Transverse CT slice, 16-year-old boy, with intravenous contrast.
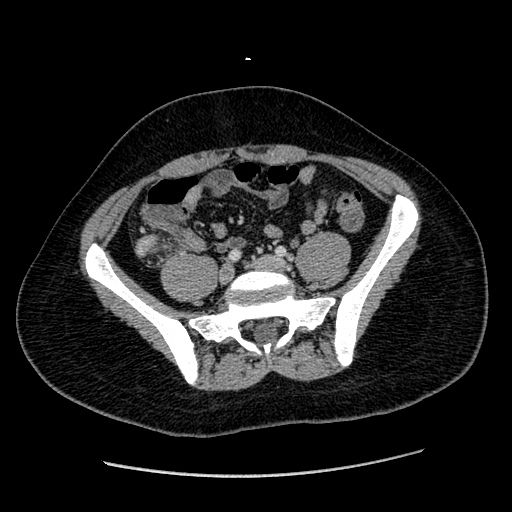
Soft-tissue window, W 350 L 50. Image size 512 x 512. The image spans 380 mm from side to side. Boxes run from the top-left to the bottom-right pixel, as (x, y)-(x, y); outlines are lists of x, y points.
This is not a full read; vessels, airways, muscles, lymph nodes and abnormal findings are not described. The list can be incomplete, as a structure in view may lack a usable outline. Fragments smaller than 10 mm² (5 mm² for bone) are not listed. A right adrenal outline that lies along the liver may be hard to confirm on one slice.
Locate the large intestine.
At (142, 174)-(202, 226); (334, 190)-(364, 232); 18.7 cm².
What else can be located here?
- Small intestine: outline (240, 160) (254, 160) (266, 165) (277, 163) (302, 165) (308, 162) (312, 164) (326, 204) (323, 221) (316, 230) (306, 235) (301, 229) (308, 218) (312, 196) (311, 188) (301, 181) (292, 183) (288, 189) (287, 202) (273, 209) (265, 197) (247, 189) (231, 185) (221, 194) (212, 191) (206, 185) (205, 175) (208, 171) (214, 168) (229, 168); 21.5 cm²
- Bones: outline (93, 244) (102, 250) (113, 272) (136, 297) (162, 315) (177, 320) (183, 326) (193, 344) (193, 353) (197, 365) (196, 377) (192, 383) (186, 380) (159, 330) (130, 303) (88, 274) (85, 258); outline (288, 296) (291, 296) (295, 301) (330, 296) (335, 301) (322, 321) (313, 329) (309, 329) (305, 325) (298, 326) (291, 337) (280, 346) (277, 344) (278, 341) (289, 331) (289, 320) (285, 316) (268, 315) (240, 320) (237, 324) (240, 337) (252, 343) (256, 351) (247, 349) (230, 335) (220, 341) (207, 339) (189, 323) (191, 319) (227, 312) (230, 304) (242, 307) (256, 306) (275, 303); (232, 271)-(287, 289); (264, 344)-(270, 353); outline (398, 195) (407, 198) (414, 205) (417, 219) (413, 230) (386, 262) (367, 293) (357, 321) (352, 358) (348, 364) (343, 365) (338, 359) (334, 343) (338, 307) (343, 296) (359, 283) (379, 255) (390, 231) (392, 209)
- Skin surface: outline (243, 86) (286, 88) (329, 104) (423, 165) (459, 203) (481, 243) (489, 306) (477, 357) (456, 381) (413, 405) (384, 415) (330, 423) (291, 423) (217, 437) (180, 437) (91, 411) (57, 393) (34, 370) (18, 338) (18, 293) (30, 265) (64, 208) (118, 139) (146, 114) (184, 96)